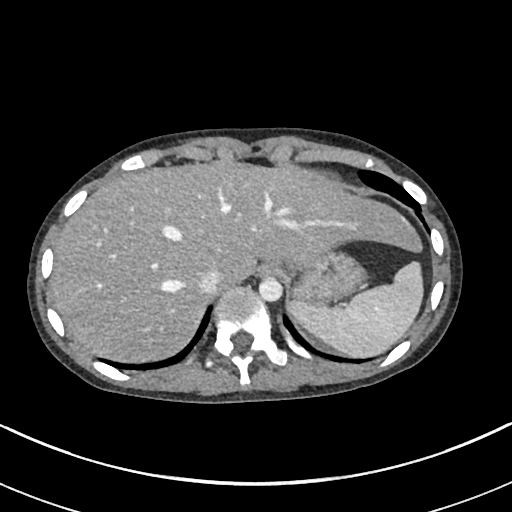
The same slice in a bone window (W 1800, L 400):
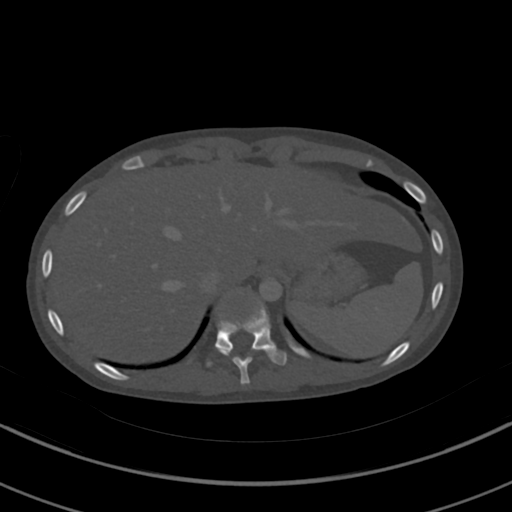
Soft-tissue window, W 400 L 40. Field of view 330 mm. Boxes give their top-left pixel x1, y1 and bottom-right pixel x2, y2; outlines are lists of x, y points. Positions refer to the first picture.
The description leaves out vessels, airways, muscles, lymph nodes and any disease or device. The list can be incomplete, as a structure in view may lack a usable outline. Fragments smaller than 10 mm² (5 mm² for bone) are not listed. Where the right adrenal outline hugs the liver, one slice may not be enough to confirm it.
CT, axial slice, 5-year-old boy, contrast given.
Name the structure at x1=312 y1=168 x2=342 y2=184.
Heart.
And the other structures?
- Spinal canal: x1=231 y1=331 x2=253 y2=349
- Right lung: outline [206, 316, 206, 324, 199, 336, 192, 343, 188, 351, 180, 359, 175, 362, 158, 366, 151, 365, 163, 362, 179, 354, 195, 338, 202, 321]; 1.3 cm²
- Left lung: outline [286, 320, 292, 326, 304, 343, 299, 341, 291, 333, 291, 331, 285, 323]; outline [362, 172, 376, 172, 392, 180, 400, 186, 418, 204, 418, 211, 417, 212, 413, 207, 407, 205, 403, 201, 401, 201, 386, 191, 376, 189, 365, 183, 360, 176]; 3.8 cm²
- Esophagus: x1=258 y1=262 x2=282 y2=275; 1.2 cm²
- Liver: outline [196, 165, 291, 170, 319, 185, 394, 210, 414, 229, 421, 248, 414, 251, 391, 243, 356, 238, 337, 243, 305, 263, 259, 259, 248, 273, 222, 286, 206, 301, 191, 337, 174, 353, 148, 361, 123, 361, 90, 351, 70, 334, 52, 300, 53, 257, 60, 233, 84, 203, 104, 186, 138, 172]; 169.3 cm²
- Spleen: outline [415, 261, 419, 263, 422, 275, 422, 294, 417, 313, 406, 331, 380, 353, 366, 357, 345, 353, 305, 328, 288, 310, 291, 300, 320, 307, 344, 308, 358, 294, 391, 284, 401, 268]; 27.3 cm²
- Stomach: outline [333, 251, 347, 254, 364, 269, 365, 279, 363, 282, 346, 294, 334, 299, 304, 300, 295, 297, 292, 293, 292, 288, 300, 276, 300, 270, 307, 264]; 10.9 cm²
- Bones: x1=41 y1=249 x2=52 y2=277; outline [49, 309, 54, 311, 61, 320, 63, 326, 62, 335, 60, 335, 50, 323, 47, 316, 47, 312]; outline [81, 191, 84, 191, 86, 193, 85, 199, 76, 210, 69, 215, 66, 215, 64, 210, 67, 203, 71, 198]; outline [95, 362, 107, 364, 115, 368, 128, 378, 123, 380, 111, 378, 98, 371, 94, 367]; x1=122 y1=156 x2=144 y2=169; outline [260, 304, 263, 306, 268, 318, 270, 326, 270, 339, 275, 344, 277, 350, 284, 352, 286, 355, 284, 364, 273, 362, 268, 354, 262, 349, 252, 349, 251, 346, 254, 336, 242, 327, 229, 336, 229, 340, 233, 347, 227, 355, 220, 352, 215, 346, 219, 328, 218, 324, 221, 320, 233, 323, 237, 321, 241, 324, 260, 308]; outline [235, 356, 241, 359, 244, 359, 248, 356, 251, 357, 251, 360, 247, 365, 247, 376, 249, 379, 249, 383, 242, 384, 240, 382, 240, 370, 232, 360, 232, 358]; x1=288 y1=339 x2=309 y2=357; outline [403, 342, 409, 342, 409, 347, 406, 351, 392, 362, 386, 365, 382, 365, 382, 363, 392, 350]; outline [406, 181, 411, 182, 421, 189, 425, 194, 426, 198, 424, 203, 420, 203, 405, 189, 403, 184]; x1=431 y1=229 x2=443 y2=254; x1=431 y1=282 x2=443 y2=309
- Skin surface: outline [273, 127, 323, 130, 367, 142, 411, 169, 439, 200, 457, 236, 462, 278, 455, 312, 436, 345, 416, 364, 371, 385, 317, 397, 240, 403, 186, 403, 115, 393, 88, 383, 61, 363, 41, 339, 27, 295, 32, 245, 54, 205, 95, 166, 148, 138, 210, 128]